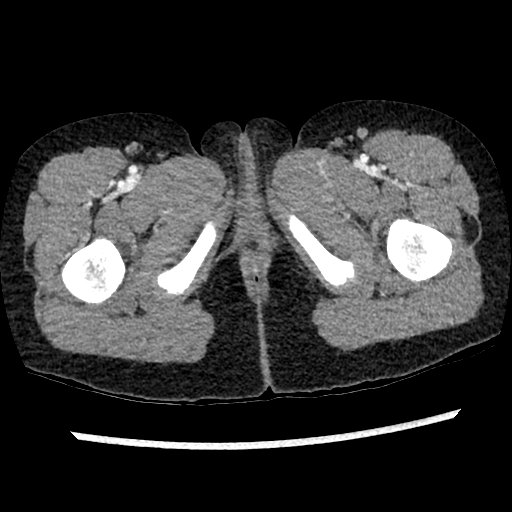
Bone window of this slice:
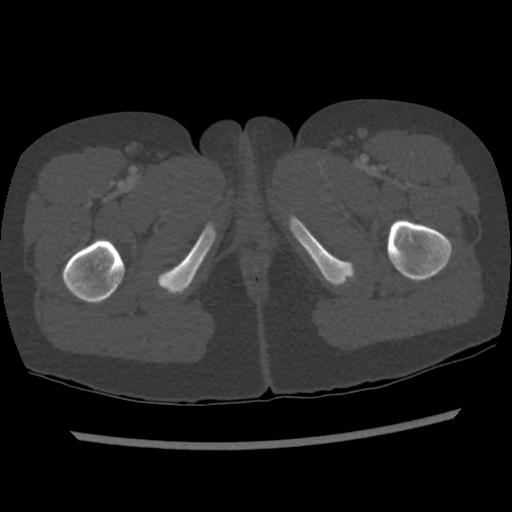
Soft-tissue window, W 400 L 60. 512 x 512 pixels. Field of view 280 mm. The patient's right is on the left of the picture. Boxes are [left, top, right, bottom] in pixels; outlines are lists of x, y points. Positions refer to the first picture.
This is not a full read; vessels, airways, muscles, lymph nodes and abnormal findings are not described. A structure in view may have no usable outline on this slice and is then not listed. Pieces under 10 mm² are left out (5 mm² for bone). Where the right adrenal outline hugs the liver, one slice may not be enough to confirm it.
Axial CT, 9-year-old female, contrast-enhanced.
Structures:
| Label | Position |
|---|---|
| Upper right femur | outline 98,239 113,243 123,262 125,273 120,284 109,297 98,302 86,302 67,288 62,278 62,271 73,254; area 8.8 cm² |
| Upper left femur | outline 399,219 428,226 440,231 448,238 451,245 449,257 444,266 434,275 419,280 411,279 398,271 391,263 387,255 388,235 391,224; area 9.0 cm² |
| Remaining bones | outline 209,222 212,224 215,230 215,238 197,269 193,279 181,293 168,293 166,289 158,284 158,276 177,265 187,255 206,224; outline 292,215 296,217 332,255 341,260 352,263 354,270 354,275 352,278 347,278 345,282 337,286 324,278 314,261 289,228 290,216 |
| Body surface (skin) | outline 363,99 406,102 442,112 467,127 487,150 510,219 510,293 500,325 490,339 405,378 309,393 269,393 244,400 153,403 100,393 72,381 36,373 26,364 1,298 1,213 18,163 35,141 71,122 122,112 164,116 195,135 220,122 245,122 256,118 270,118 296,127 324,108 |